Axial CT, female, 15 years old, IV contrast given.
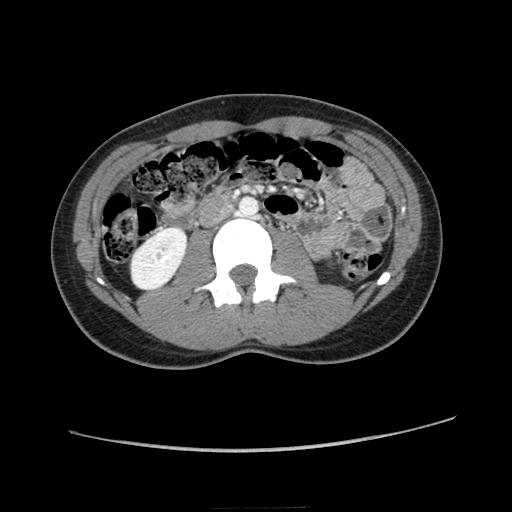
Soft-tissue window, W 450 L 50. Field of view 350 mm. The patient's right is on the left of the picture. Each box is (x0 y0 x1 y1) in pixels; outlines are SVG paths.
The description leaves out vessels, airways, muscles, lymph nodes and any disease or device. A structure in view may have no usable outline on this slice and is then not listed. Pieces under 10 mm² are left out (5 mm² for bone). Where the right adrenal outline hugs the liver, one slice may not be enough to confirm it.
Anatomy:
- Large bowel: outline M115 191L126 192L136 205L152 207L158 217L157 228L139 239L135 243L131 254L122 262H112L107 259L104 253L101 231L103 205L109 195Z; outline M229 138L237 142L240 159L200 193L192 192L183 201L159 207L153 203L150 194L137 191L130 181V174L138 165L167 151H178L200 139L221 141Z; (341 250 383 280)
- Right kidney: (130 228 186 289)
- Small bowel: outline M253 130L278 132L299 139L325 140L361 161L383 186L391 212L392 228L381 243V249L362 252L334 248L328 259L312 260L297 233L284 219L269 214L261 203L270 194L283 193L295 198L306 211L326 212L322 189L289 181L239 185L227 199L207 202L191 228L164 222L161 216L167 208L192 197L197 203L222 182L243 158L237 136Z
- Bone: outline M239 217L254 221L267 232L272 248L271 270L289 276L294 281L281 283L273 301L266 299L256 303L252 298L257 269L251 264L241 263L228 272L241 300L235 304L225 303L216 306L211 291L203 287L216 277L214 239L223 225Z; (377 272 389 284)
- Body surface (skin): outline M222 94H289L341 106L380 125L418 163L431 185L439 209L441 260L423 309L393 343L370 355L339 363H302L261 353H242L202 367L160 369L133 363L107 352L77 325L58 290L50 257L54 219L70 181L86 159L117 132L176 106Z